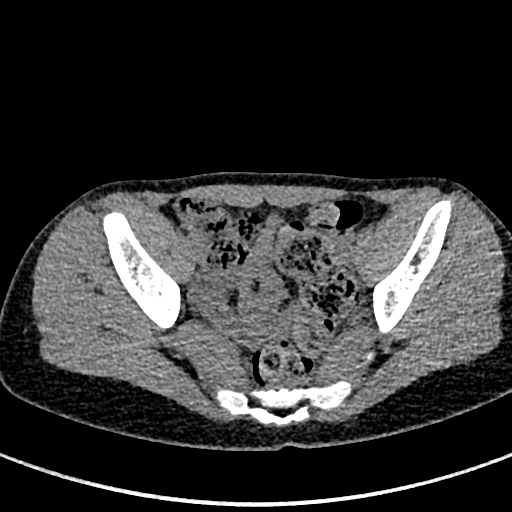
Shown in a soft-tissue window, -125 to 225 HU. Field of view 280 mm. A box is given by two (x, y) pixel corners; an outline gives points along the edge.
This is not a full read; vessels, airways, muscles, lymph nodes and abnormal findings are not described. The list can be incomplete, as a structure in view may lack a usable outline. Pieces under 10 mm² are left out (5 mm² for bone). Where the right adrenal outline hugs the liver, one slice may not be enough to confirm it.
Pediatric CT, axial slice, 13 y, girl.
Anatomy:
- Large intestine: outline (184, 195) (209, 198) (234, 210) (260, 213) (261, 224) (243, 266) (223, 273) (206, 270) (202, 263) (201, 239) (183, 228) (174, 217) (172, 204) (176, 198); outline (336, 198) (354, 198) (365, 207) (363, 222) (340, 232) (333, 241) (335, 252) (357, 272) (363, 285) (363, 296) (341, 322) (326, 350) (315, 356) (305, 351) (292, 333) (291, 310) (299, 286) (276, 267) (273, 250) (276, 235) (284, 224) (300, 218) (312, 204); about 40.9 cm² on this slice
- Gonad (ovary): (188, 280)-(223, 311); about 2.7 cm² on this slice
- Small intestine: outline (271, 211) (284, 216) (273, 237) (268, 264) (291, 296) (287, 314) (289, 337) (271, 337) (246, 349) (200, 317) (221, 307) (225, 290) (218, 282) (196, 275) (201, 271) (217, 275) (242, 272) (251, 259); about 17.9 cm² on this slice
- Rectum: outline (277, 339) (291, 341) (315, 361) (314, 373) (306, 384) (289, 387) (259, 387) (254, 381) (249, 362) (251, 352) (260, 345); about 7.8 cm² on this slice
- Skeleton: outline (113, 212) (123, 215) (145, 252) (179, 288) (179, 310) (169, 327) (161, 327) (144, 312) (116, 271) (103, 225) (104, 218); outline (221, 391) (230, 391) (242, 394) (246, 399) (245, 404) (249, 409) (260, 408) (265, 410) (269, 414) (280, 418) (292, 415) (303, 407) (306, 408) (308, 415) (307, 417) (301, 420) (292, 419) (287, 423) (277, 424) (272, 421) (264, 423) (250, 413) (232, 413) (228, 408) (221, 404) (222, 403) (218, 398) (218, 393); outline (339, 382) (346, 382) (349, 385) (349, 391) (337, 405) (328, 408) (323, 408) (315, 405) (313, 403) (315, 401) (309, 397) (302, 397) (290, 405) (269, 405) (264, 403) (263, 399) (253, 393) (260, 391) (266, 392) (269, 390) (277, 392) (282, 388) (288, 391) (294, 389) (320, 389) (330, 387); outline (441, 201) (449, 201) (450, 214) (438, 256) (401, 317) (388, 331) (381, 331) (373, 307) (374, 288) (402, 261) (427, 212)
- Outer skin contour: outline (211, 172) (305, 172) (356, 178) (433, 177) (467, 188) (510, 227) (510, 395) (440, 423) (360, 443) (274, 451) (216, 451) (166, 445) (89, 427) (34, 407) (2, 388) (1, 297) (24, 252) (41, 229) (79, 196) (103, 184)